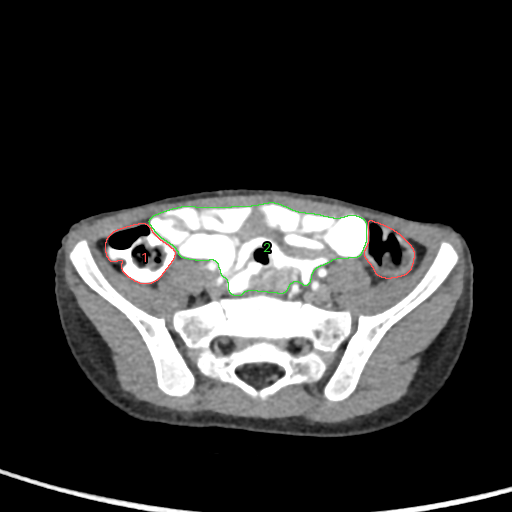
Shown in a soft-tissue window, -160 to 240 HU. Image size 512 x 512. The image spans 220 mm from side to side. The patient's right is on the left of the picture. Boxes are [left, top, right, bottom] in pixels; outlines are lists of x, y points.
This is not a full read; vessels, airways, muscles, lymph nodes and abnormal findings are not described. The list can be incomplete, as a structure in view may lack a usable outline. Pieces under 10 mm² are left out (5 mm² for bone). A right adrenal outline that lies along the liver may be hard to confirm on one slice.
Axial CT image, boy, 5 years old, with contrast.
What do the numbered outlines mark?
1: large bowel
2: small bowel
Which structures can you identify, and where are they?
[{"structure": "small bowel", "location": ["outline 268,202 334,218 347,215 363,218 366,242 361,254 333,259 317,267 307,285 294,281 283,293 248,290 241,295 233,295 214,260 181,257 148,221 155,214 181,206 230,207"]},
{"structure": "large bowel", "location": ["outline 138,223 147,224 161,240 175,251 173,260 162,275 151,283 139,283 128,277 122,271 122,261 110,261 105,252 106,239 113,231", "[364, 220, 414, 278]"]},
{"structure": "bone", "location": ["outline 82,241 87,244 98,270 115,291 148,315 163,319 175,348 193,377 193,385 186,393 170,395 160,388 154,361 138,329 120,309 93,289 80,275 70,254", "outline 257,296 349,313 349,332 339,342 331,361 318,378 289,383 262,397 260,392 263,389 286,374 286,370 276,362 250,361 234,368 235,376 253,388 256,395 201,370 198,350 188,346 174,327 175,314 214,301 with a hole 220,334 237,338 236,348 228,355 217,355 209,347 210,340 with a hole 291,337 310,339 313,350 297,357 291,355 285,349", "outline 443,243 449,244 457,256 447,275 426,298 386,330 364,364 353,390 342,399 329,399 325,389 357,331 360,316 383,313 412,292 431,267"]},
{"structure": "body surface (skin)", "location": ["outline 226,188 287,190 328,196 393,216 442,224 463,238 473,268 469,330 450,377 424,408 401,423 380,431 350,437 311,438 147,422 123,413 96,391 68,347 58,314 54,261 64,235 77,222 96,214 168,197"]}]